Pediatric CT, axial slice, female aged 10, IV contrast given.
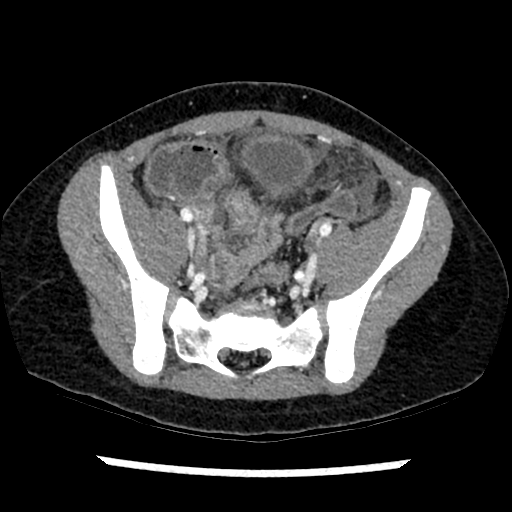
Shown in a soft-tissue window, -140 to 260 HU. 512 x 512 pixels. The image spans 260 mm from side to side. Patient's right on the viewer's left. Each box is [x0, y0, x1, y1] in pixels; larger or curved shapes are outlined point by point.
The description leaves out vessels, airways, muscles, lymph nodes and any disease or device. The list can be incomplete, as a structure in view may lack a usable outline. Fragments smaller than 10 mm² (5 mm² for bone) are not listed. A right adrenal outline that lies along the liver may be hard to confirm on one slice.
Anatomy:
Small bowel: outline 234,186 248,190 266,215 283,212 283,242 233,288 215,293 210,289 206,270 195,268 196,225 191,207 208,202 with a hole 239,233 251,233 253,238 240,252 231,254 222,245 220,237; area 15.7 cm². Large bowel at outline 196,140 213,142 223,152 229,166 229,178 225,186 212,197 200,201 177,201 151,194 146,188 145,175 152,152 164,144; outline 279,261 286,261 289,264 289,272 285,281 282,283 252,289 240,289 240,286 244,280 256,268 264,264; outline 342,187 347,188 355,200 356,211 354,215 346,216 336,213 327,213 321,215 310,221 302,233 297,236 291,235 284,230 284,224 290,215 303,208 323,201; area 17.5 cm². Bladder: outline 267,133 290,136 306,145 313,156 313,168 306,180 292,193 279,199 269,196 256,182 245,168 241,157 248,142; area 9.0 cm². The bone is at outline 103,165 108,166 113,174 124,225 136,259 150,277 168,288 162,316 165,352 162,367 154,374 142,373 133,364 135,322 130,281 125,266 104,235 99,217 99,187; outline 181,297 193,304 206,321 232,312 242,317 270,318 282,328 313,307 322,335 306,364 276,366 256,373 271,359 267,348 245,351 223,347 216,357 234,374 229,376 179,356 174,332 168,322; outline 414,187 422,187 430,192 420,235 410,251 380,278 368,298 354,342 353,374 345,382 330,381 325,375 325,354 329,340 329,326 326,320 328,303 351,294 377,269 398,232. Body surface (skin) at outline 227,81 286,82 326,92 388,128 424,155 447,178 493,243 510,279 510,298 497,338 483,370 470,385 419,407 363,423 284,435 239,436 200,433 163,425 56,387 30,371 1,300 2,214 40,171 86,136 170,94.